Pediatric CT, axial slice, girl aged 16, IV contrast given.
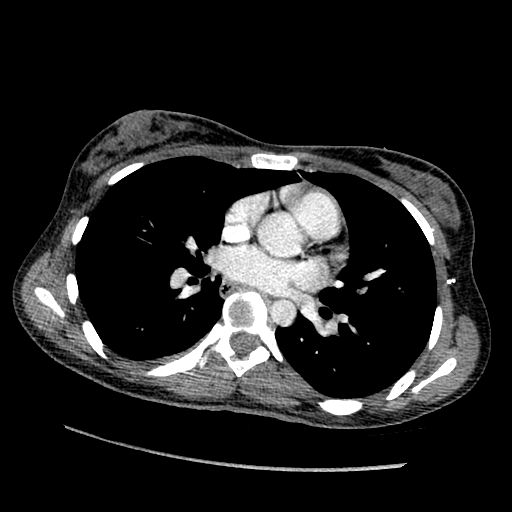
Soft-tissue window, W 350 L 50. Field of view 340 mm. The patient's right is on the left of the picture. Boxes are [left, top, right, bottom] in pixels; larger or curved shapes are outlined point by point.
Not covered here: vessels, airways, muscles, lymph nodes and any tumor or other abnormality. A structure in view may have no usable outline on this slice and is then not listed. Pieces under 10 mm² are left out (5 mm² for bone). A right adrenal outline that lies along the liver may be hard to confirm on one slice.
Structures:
- Right breast: outline 141,110 178,112 204,118 238,132 245,137 245,141 241,144 208,143 191,139 173,141 126,157 103,169 88,183 75,181 70,175 70,169 83,148 121,117
- Right lung: outline 184,156 200,156 235,168 291,171 298,179 235,200 224,212 219,240 206,249 200,249 190,235 184,241 189,252 193,256 199,255 208,267 204,276 219,283 217,290 223,301 220,315 211,328 181,351 150,359 127,357 103,342 82,303 76,279 77,247 92,212 111,187 148,164 with a hole 177,267 188,270 191,284 201,283 197,293 182,300 176,296 178,292 169,286 169,276
- Heart: outline 297,182 308,182 327,191 336,200 345,221 347,257 327,285 307,299 296,302 228,277 208,263 208,252 220,243 226,213 232,204 247,196
- Esophagus: [219, 280, 236, 297]
- Spinal canal: [229, 331, 254, 353]
- Left lung: outline 315,172 348,174 394,198 419,227 433,262 435,308 423,348 394,381 366,395 338,397 319,391 288,360 276,338 277,330 289,328 304,318 322,338 340,338 339,326 344,324 355,336 364,339 347,313 336,312 320,299 321,292 327,288 346,288 346,282 340,275 350,262 351,248 350,228 340,202 329,189 306,178 306,174 with a hole 380,264 387,271 381,278 369,282 370,288 358,296 355,288 363,284 358,278
- Left breast: outline 354,146 406,154 429,162 446,173 461,190 471,212 473,236 469,247 462,253 453,253 438,222 413,193 391,179 340,158 338,152 342,148
- Bones: outline 36,288 44,289 51,294 55,302 63,312 62,316 51,307 45,304 38,297 35,292; [66, 274, 77, 303]; outline 84,217 87,218 87,223 79,240 76,243 74,243 72,241 73,232 78,222; outline 87,321 91,324 101,341 102,351 105,356 104,357 100,355 91,346 84,334 83,324; outline 136,163 140,163 141,166 128,173 114,183 109,183 110,178 114,174 127,166; outline 250,291 259,294 266,307 266,325 273,332 281,360 274,356 257,333 240,329 233,331 229,337 229,344 234,352 230,356 232,361 246,360 250,353 259,346 265,348 269,353 267,359 252,366 240,376 236,375 225,358 214,348 219,341 218,338 204,348 201,356 207,358 202,366 196,363 190,369 165,376 148,373 195,349 216,324 221,326 225,324 223,308 226,299 232,294 with a hole 240,296 251,306 254,321 249,327 242,328 231,325 235,313 229,306; [251, 154, 296, 169]; [320, 400, 361, 415]; outline 410,371 414,373 414,378 411,383 396,397 392,399 387,399 394,385; outline 403,199 414,206 424,217 429,226 433,229 433,243 430,243 415,218 402,202; outline 450,358 454,358 456,361 456,364 450,372 428,382 417,392 414,392 412,390 423,380 427,379 432,375 445,361; outline 438,307 441,309 442,323 438,338 434,345 430,348 429,340 434,322 434,315
- Skin surface: outline 137,110 169,110 201,116 272,144 384,148 420,158 441,169 461,190 471,211 473,275 489,319 489,356 475,384 449,405 401,425 381,429 332,430 257,415 183,409 134,399 97,385 52,359 33,341 16,315 12,300 16,274 54,215 72,164 80,151 105,127